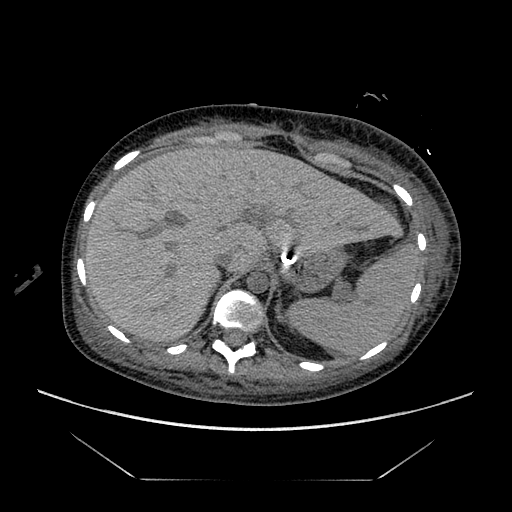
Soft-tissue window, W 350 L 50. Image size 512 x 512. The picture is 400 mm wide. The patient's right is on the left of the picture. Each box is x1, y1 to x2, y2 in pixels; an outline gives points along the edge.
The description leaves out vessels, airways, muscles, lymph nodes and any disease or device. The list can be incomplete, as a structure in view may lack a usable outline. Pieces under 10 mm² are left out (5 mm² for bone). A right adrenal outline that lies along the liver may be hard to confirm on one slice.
Axial CT image, female aged 15.
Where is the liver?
Outline [189, 148, 258, 149, 299, 160, 377, 202, 397, 221, 402, 235, 380, 235, 315, 250, 306, 250, 297, 241, 288, 240, 276, 251, 265, 250, 257, 262, 240, 272, 232, 272, 217, 263, 219, 282, 186, 334, 170, 342, 138, 337, 112, 322, 94, 298, 86, 265, 90, 227, 101, 200, 122, 176, 150, 158].
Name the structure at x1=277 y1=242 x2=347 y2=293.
Stomach.
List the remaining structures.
Vertebral canal: x1=223 y1=327 x2=246 y2=345
Spleen: outline [404, 246, 417, 247, 417, 270, 403, 311, 384, 338, 360, 353, 350, 354, 310, 338, 292, 323, 287, 312, 301, 300, 328, 298, 349, 304, 358, 296, 356, 286, 359, 277, 372, 265]
Pancreas: x1=332 y1=279 x2=352 y2=300
Left adrenal: outline [277, 293, 279, 293, 280, 296, 281, 310, 293, 329, 290, 329, 285, 326, 275, 316, 274, 303]
Bone: x1=77 y1=260 x2=85 y2=282; x1=84 y1=202 x2=93 y2=220; x1=109 y1=326 x2=127 y2=341; outline [131, 152, 135, 152, 136, 155, 121, 167, 116, 168, 116, 163]; x1=168 y1=344 x2=185 y2=353; outline [217, 340, 222, 342, 232, 351, 239, 350, 247, 344, 252, 343, 255, 351, 251, 355, 239, 358, 235, 362, 233, 370, 231, 371, 229, 369, 228, 361, 225, 356, 213, 347, 213, 344]; outline [235, 290, 244, 292, 251, 297, 253, 302, 249, 303, 243, 300, 236, 300, 229, 309, 226, 318, 231, 322, 239, 323, 239, 326, 225, 326, 214, 319, 214, 311, 220, 299, 225, 294]; x1=301 y1=362 x2=321 y2=371; x1=363 y1=343 x2=385 y2=358; x1=395 y1=186 x2=411 y2=204; x1=411 y1=284 x2=420 y2=301; x1=418 y1=234 x2=425 y2=249
Body surface (skin): outline [214, 104, 257, 104, 354, 118, 411, 147, 436, 177, 451, 205, 459, 231, 461, 257, 457, 279, 447, 304, 429, 332, 400, 365, 380, 379, 343, 395, 311, 403, 213, 403, 173, 395, 132, 381, 91, 361, 73, 344, 62, 314, 62, 244, 70, 211, 82, 184, 107, 151, 136, 128, 172, 112]